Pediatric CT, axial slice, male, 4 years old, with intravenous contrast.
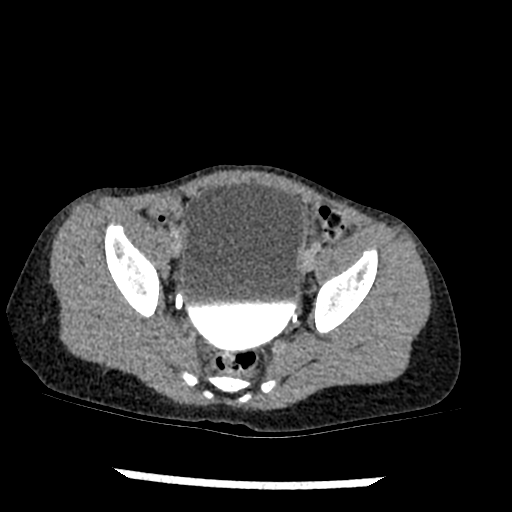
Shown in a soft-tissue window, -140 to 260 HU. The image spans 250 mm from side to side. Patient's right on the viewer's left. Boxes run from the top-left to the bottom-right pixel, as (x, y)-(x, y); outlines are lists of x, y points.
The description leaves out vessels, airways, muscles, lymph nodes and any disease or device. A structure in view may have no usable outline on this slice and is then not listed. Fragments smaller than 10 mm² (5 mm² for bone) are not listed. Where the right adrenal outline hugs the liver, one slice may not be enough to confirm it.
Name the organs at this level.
Small bowel, large bowel, bladder and rectum.
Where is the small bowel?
At (147, 195)-(184, 224).
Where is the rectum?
At (205, 349)-(258, 380).
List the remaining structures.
Large bowel: (310, 203)-(348, 243)
Bladder: outline (231, 182) (269, 184) (292, 193) (301, 205) (307, 228) (300, 258) (299, 297) (291, 317) (269, 341) (239, 350) (222, 349) (207, 341) (192, 323) (181, 292) (186, 206) (200, 191)
Bone: outline (112, 224) (122, 227) (123, 233) (130, 243) (156, 271) (159, 283) (158, 301) (154, 312) (150, 316) (142, 315) (131, 306) (111, 276) (106, 261) (105, 236) (106, 230); (183, 373)-(196, 385); (204, 392)-(212, 398); (209, 376)-(248, 391); (240, 394)-(250, 401); (261, 380)-(275, 392); outline (373, 249) (377, 254) (376, 274) (365, 297) (340, 324) (327, 332) (320, 332) (316, 327) (314, 317) (315, 303) (320, 288) (328, 280) (351, 267) (365, 251)
Body surface (skin): outline (231, 164) (266, 165) (293, 172) (350, 200) (395, 217) (415, 234) (443, 278) (458, 331) (460, 362) (457, 377) (440, 401) (416, 411) (316, 429) (259, 432) (218, 423) (145, 416) (83, 401) (55, 391) (32, 371) (16, 343) (8, 305) (34, 244) (52, 218) (69, 203) (94, 190) (153, 185) (212, 166)